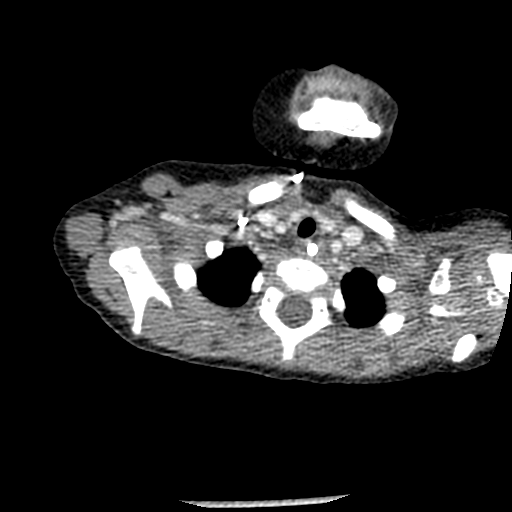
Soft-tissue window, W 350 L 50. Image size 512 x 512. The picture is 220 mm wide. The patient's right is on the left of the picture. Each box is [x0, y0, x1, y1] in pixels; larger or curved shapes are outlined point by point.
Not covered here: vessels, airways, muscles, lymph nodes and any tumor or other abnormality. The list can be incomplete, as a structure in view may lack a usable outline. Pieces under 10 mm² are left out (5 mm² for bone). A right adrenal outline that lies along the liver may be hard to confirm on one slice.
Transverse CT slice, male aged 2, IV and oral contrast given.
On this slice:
[{"structure": "right lung", "location": ["[198, 250, 257, 305]"]},
{"structure": "spinal canal", "location": ["[277, 293, 313, 330]"]},
{"structure": "esophagus", "location": ["[299, 240, 325, 259]"]},
{"structure": "left lung", "location": ["[342, 270, 383, 326]"]},
{"structure": "skeleton", "location": ["outline 134,246 139,249 140,255 155,282 168,297 170,303 170,305 168,305 155,296 150,296 146,300 144,306 138,333 132,328 135,317 134,309 124,280 109,263 110,256 115,251", "[174, 263, 195, 290]", "[206, 240, 222, 257]", "[249, 181, 282, 204]", "[253, 273, 263, 291]", "outline 270,287 277,289 283,294 274,311 275,315 285,326 292,329 305,325 312,318 313,309 311,301 313,298 323,298 326,303 328,313 327,319 330,322 299,341 294,346 292,356 289,359 283,358 284,347 282,345 282,340 261,317 259,312 262,299 266,290", "[276, 258, 327, 291]", "[297, 97, 380, 137]", "[332, 289, 343, 309]", "outline 351,200 362,208 384,219 392,227 393,237 391,239 386,238 352,215 347,208 347,201", "[378, 276, 395, 292]", "[380, 312, 403, 335]", "[430, 259, 450, 293]", "[430, 305, 460, 315]", "[452, 334, 476, 361]", "[487, 253, 511, 295]", "[487, 288, 502, 306]"]},
{"structure": "outer skin contour", "location": ["outline 321,66 342,66 366,76 380,85 395,104 396,118 389,143 363,175 366,185 377,196 412,215 484,208 510,219 510,306 491,352 479,365 459,372 382,384 313,383 197,365 146,351 123,339 84,303 62,269 54,238 61,219 74,205 161,162 243,162 255,158 259,149 252,118 261,89 286,70"]}]